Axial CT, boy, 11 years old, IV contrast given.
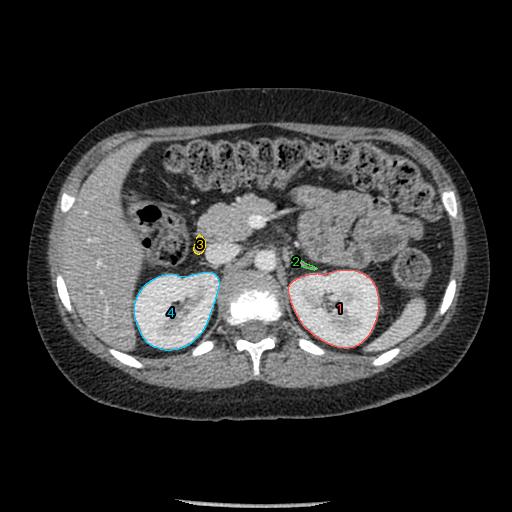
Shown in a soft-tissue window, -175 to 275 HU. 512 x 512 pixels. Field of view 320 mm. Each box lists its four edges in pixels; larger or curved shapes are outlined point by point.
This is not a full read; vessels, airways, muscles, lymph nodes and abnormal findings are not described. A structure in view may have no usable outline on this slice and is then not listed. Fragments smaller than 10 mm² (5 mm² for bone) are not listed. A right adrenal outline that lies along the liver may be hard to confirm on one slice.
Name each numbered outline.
1: left kidney
2: left adrenal gland
3: duodenum
4: right kidney
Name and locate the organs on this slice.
- Liver: outline (136, 140) (147, 143) (127, 170) (120, 191) (122, 217) (142, 250) (142, 261) (130, 301) (134, 348) (125, 351) (103, 341) (80, 317) (62, 275) (60, 252) (66, 221) (85, 181) (106, 157)
- Large intestine: outline (131, 193) (144, 194) (178, 211) (188, 232) (188, 253) (183, 262) (167, 266) (151, 263) (147, 259) (144, 246) (126, 217) (125, 204); outline (261, 138) (360, 142) (409, 160) (431, 182) (441, 215) (437, 220) (428, 221) (402, 213) (383, 195) (353, 187) (328, 167) (305, 166) (293, 179) (278, 186) (216, 191) (169, 172) (162, 161) (163, 150) (178, 142); left=392, top=248, right=430, bottom=294
- Right kidney: outline (202, 272) (214, 273) (219, 281) (215, 301) (202, 332) (191, 343) (178, 349) (165, 350) (147, 343) (134, 317) (134, 303) (142, 287) (161, 275) (188, 276)
- Duodenum: left=193, top=234, right=205, bottom=254
- Pancreas: outline (250, 192) (274, 204) (277, 207) (276, 210) (269, 216) (252, 213) (247, 218) (246, 224) (253, 232) (241, 241) (209, 241) (198, 229) (198, 218) (212, 205) (219, 202) (231, 203) (238, 197)
- Spinal canal: left=241, top=321, right=266, bottom=341
- Left kidney: outline (336, 270) (355, 270) (365, 274) (374, 283) (378, 295) (378, 312) (371, 332) (361, 343) (348, 348) (331, 345) (306, 329) (296, 315) (288, 294) (288, 286) (296, 278)
- Small intestine: outline (302, 185) (378, 195) (395, 212) (417, 218) (423, 225) (423, 235) (418, 241) (410, 239) (390, 257) (366, 267) (348, 267) (313, 259) (301, 248) (297, 232) (300, 211) (290, 197) (292, 189)
- Left adrenal gland: left=291, top=255, right=317, bottom=270
- Spleen: outline (416, 297) (421, 297) (425, 305) (424, 316) (418, 327) (401, 341) (385, 349) (380, 351) (365, 350) (364, 348) (379, 337) (399, 317) (406, 305)
- Bones: left=57, top=277, right=70, bottom=309; left=61, top=194, right=74, bottom=211; left=111, top=350, right=141, bottom=367; left=193, top=341, right=212, bottom=355; left=228, top=290, right=280, bottom=323; outline (266, 338) (271, 338) (274, 341) (274, 345) (273, 347) (264, 349) (261, 352) (257, 367) (258, 373) (255, 373) (254, 362) (250, 353) (246, 349) (239, 350) (236, 346) (236, 343) (238, 340) (245, 340) (252, 343) (257, 343); left=300, top=339, right=322, bottom=354; left=374, top=349, right=398, bottom=365; left=440, top=281, right=455, bottom=312; left=442, top=192, right=456, bottom=215
- Skin surface: outline (226, 88) (316, 88) (372, 98) (417, 119) (453, 155) (471, 185) (483, 220) (489, 252) (489, 289) (475, 337) (461, 360) (439, 382) (414, 395) (344, 415) (309, 419) (193, 421) (145, 415) (100, 403) (76, 388) (57, 367) (34, 320) (26, 273) (32, 224) (53, 173) (88, 131) (117, 112) (159, 98)